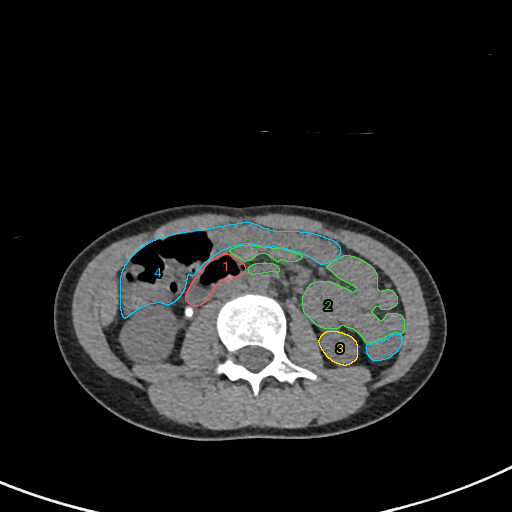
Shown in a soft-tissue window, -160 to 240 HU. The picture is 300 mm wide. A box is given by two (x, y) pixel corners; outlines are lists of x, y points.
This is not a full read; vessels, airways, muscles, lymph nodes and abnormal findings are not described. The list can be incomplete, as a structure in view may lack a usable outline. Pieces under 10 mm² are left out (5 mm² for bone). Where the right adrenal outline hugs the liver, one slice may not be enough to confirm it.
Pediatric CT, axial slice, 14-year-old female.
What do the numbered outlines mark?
1: duodenum
2: small intestine
3: left kidney
4: large intestine
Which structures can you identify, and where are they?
- Liver: (100, 276)-(117, 325)
- Duodenum: outline (222, 254) (230, 254) (241, 261) (245, 266) (245, 272) (239, 276) (221, 281) (214, 287) (211, 295) (206, 301) (197, 306) (191, 305) (185, 300) (185, 295) (190, 284) (198, 272) (209, 261)
- Small intestine: outline (248, 244) (262, 247) (286, 249) (296, 252) (300, 254) (302, 257) (296, 261) (286, 261) (281, 259) (278, 262) (267, 254) (260, 253) (250, 260) (243, 261) (229, 251) (231, 248) (236, 246); (247, 262)-(279, 274); outline (343, 255) (354, 256) (369, 264) (377, 274) (377, 288) (380, 291) (389, 289) (395, 293) (395, 306) (389, 309) (376, 306) (371, 311) (380, 320) (387, 313) (400, 314) (404, 319) (402, 333) (394, 332) (384, 338) (366, 342) (352, 328) (343, 325) (336, 329) (323, 328) (304, 313) (302, 296) (313, 282) (333, 282) (352, 292) (356, 289) (326, 267)
- Large intestine: outline (242, 222) (274, 231) (317, 234) (336, 242) (340, 253) (335, 259) (320, 264) (303, 253) (282, 247) (251, 243) (235, 245) (211, 257) (194, 275) (189, 274) (183, 292) (174, 302) (168, 305) (150, 303) (125, 318) (122, 316) (120, 276) (126, 262) (138, 249) (163, 236); (365, 334)-(402, 360)
- Right kidney: outline (153, 305) (166, 307) (175, 317) (176, 333) (173, 346) (166, 358) (161, 361) (136, 363) (129, 358) (120, 344) (119, 332) (133, 315)
- Left kidney: (318, 331)-(357, 365)
- Skeleton: outline (246, 295) (263, 296) (277, 303) (285, 319) (283, 352) (292, 364) (314, 374) (314, 379) (298, 376) (290, 382) (267, 375) (260, 380) (255, 394) (248, 380) (232, 380) (224, 372) (218, 371) (219, 366) (229, 360) (257, 374) (274, 359) (271, 350) (258, 344) (248, 343) (230, 350) (220, 337) (217, 322) (222, 308) (228, 302)
- Outer skin contour: outline (188, 204) (309, 206) (356, 218) (401, 241) (430, 273) (445, 311) (445, 344) (429, 378) (403, 405) (374, 423) (345, 433) (305, 439) (183, 439) (149, 431) (109, 411) (77, 381) (62, 356) (54, 328) (58, 286) (71, 262) (107, 231) (149, 212)